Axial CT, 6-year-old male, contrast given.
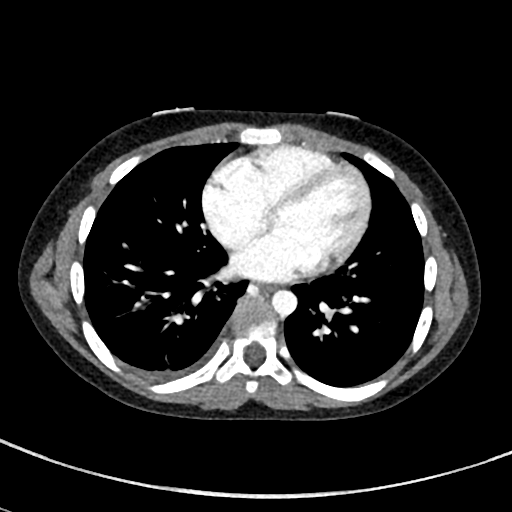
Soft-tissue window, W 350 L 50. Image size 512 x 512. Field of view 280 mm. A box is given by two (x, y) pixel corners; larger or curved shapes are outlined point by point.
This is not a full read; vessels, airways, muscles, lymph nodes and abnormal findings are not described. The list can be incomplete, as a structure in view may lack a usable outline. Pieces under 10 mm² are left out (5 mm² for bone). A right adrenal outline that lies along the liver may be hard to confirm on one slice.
On this slice:
Right lung at outline (207, 144) (234, 145) (205, 178) (199, 199) (201, 233) (209, 235) (221, 247) (226, 259) (224, 263) (219, 262) (214, 271) (195, 280) (200, 287) (189, 298) (189, 305) (196, 308) (208, 292) (219, 302) (222, 298) (218, 284) (230, 286) (246, 282) (246, 285) (214, 339) (194, 361) (174, 369) (166, 352) (163, 368) (140, 367) (125, 361) (106, 344) (90, 316) (84, 275) (86, 243) (102, 205) (118, 183) (136, 167) (171, 148) with a hole (183, 218) (190, 226) (181, 236) (173, 222) with a hole (121, 241) (130, 247) (130, 252) (121, 249) with a hole (139, 259) (146, 271) (144, 274) (131, 272) (122, 266) (127, 261) (136, 263) with a hole (164, 269) (174, 269) (176, 273) (169, 279) (162, 278) (159, 272) with a hole (103, 270) (114, 279) (125, 277) (146, 289) (172, 289) (174, 294) (167, 300) (156, 296) (144, 312) (115, 318) (138, 298) (139, 291) (117, 284) (105, 289) (109, 279) with a hole (182, 300) (186, 301) (186, 310) (192, 318) (178, 329) (180, 338) (175, 338) (173, 325) (160, 334) (159, 328) (163, 323) (160, 319). The heart is at outline (272, 144) (296, 145) (339, 158) (354, 167) (367, 185) (369, 214) (365, 230) (348, 258) (326, 274) (301, 281) (279, 281) (249, 271) (240, 266) (215, 237) (205, 219) (203, 190) (218, 165) (237, 151). The vertebral canal is at (243, 343)-(266, 367). The esophagus is at (262, 284)-(278, 294). The left lung is at outline (345, 154) (361, 158) (390, 178) (409, 203) (424, 250) (425, 295) (404, 355) (371, 381) (337, 387) (313, 378) (295, 363) (284, 341) (282, 325) (297, 304) (292, 286) (339, 266) (366, 229) (371, 207) (369, 189) (361, 173) (345, 159). The bone is at (70, 263)-(83, 301); (78, 208)-(94, 240); outline (86, 323) (93, 329) (106, 347) (115, 365) (114, 369) (107, 366) (91, 348) (84, 334) (84, 324); (110, 158)-(137, 182); outline (270, 327) (273, 329) (270, 335) (275, 342) (275, 356) (291, 376) (287, 382) (281, 383) (269, 374) (256, 373) (266, 359) (266, 350) (257, 340) (252, 340) (242, 349) (242, 358) (249, 369) (248, 373) (236, 372) (224, 381) (213, 375) (191, 387) (168, 393) (160, 393) (154, 390) (156, 386) (183, 378) (199, 370) (225, 344) (228, 353) (218, 366) (221, 367) (232, 356) (234, 344) (237, 340) (246, 339) (257, 328); (242, 129)-(280, 143); (247, 382)-(256, 391); outline (297, 373) (300, 373) (322, 384) (335, 388) (358, 388) (377, 382) (383, 382) (383, 386) (375, 393) (362, 399) (356, 401) (345, 401) (329, 397) (305, 385) (297, 377); (365, 154)-(392, 176); (412, 205)-(427, 234); outline (426, 308) (428, 308) (431, 311) (431, 321) (423, 341) (416, 349) (414, 348) (414, 335) (421, 314); (425, 258)-(436, 289). Body surface (skin) at outline (172, 108) (341, 112) (384, 128) (417, 150) (440, 175) (457, 201) (471, 234) (479, 268) (481, 295) (477, 320) (454, 361) (425, 387) (392, 407) (358, 417) (317, 421) (210, 420) (151, 413) (113, 399) (72, 371) (43, 339) (22, 302) (17, 273) (26, 235) (55, 185) (97, 142) (130, 122).